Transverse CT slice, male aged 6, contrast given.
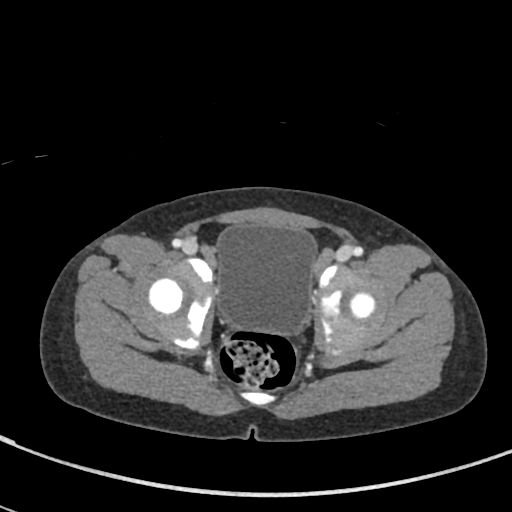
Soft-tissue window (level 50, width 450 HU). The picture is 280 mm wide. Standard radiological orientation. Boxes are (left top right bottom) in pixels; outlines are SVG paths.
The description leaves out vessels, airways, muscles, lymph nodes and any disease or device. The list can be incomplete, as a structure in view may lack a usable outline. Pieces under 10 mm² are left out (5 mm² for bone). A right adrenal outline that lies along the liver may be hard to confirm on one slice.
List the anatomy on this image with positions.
[{"structure": "right femoral head", "location": ["(149 279 182 312)"], "area": "2.7 cm²"},
{"structure": "rectum", "location": ["outline M236 330L261 331L287 337L298 353L293 382L278 391L243 388L230 382L219 370L216 358L219 346Z"], "area": "12.5 cm²"},
{"structure": "urinary bladder", "location": ["outline M235 224L294 227L313 237L315 252L311 265L309 311L297 332L245 329L220 312L218 239L223 231Z"], "area": "28.4 cm²"},
{"structure": "left femoral head", "location": ["(349 291 375 318)"], "area": "1.7 cm²"},
{"structure": "other bones", "location": ["(174 338 198 348)", "outline M208 297L210 298V303L203 319L201 330L199 334L196 336L188 326L190 323L188 319V313L191 305L195 301L201 306H203Z", "(189 258 211 281)", "(243 392 273 403)", "(320 266 336 286)", "(322 291 340 314)"]},
{"structure": "skin surface", "location": ["outline M248 186L307 190L351 200L392 219L427 244L464 282L481 314L487 359L483 381L473 398L450 415L410 427L359 437L285 444L247 439H199L152 431L98 417L61 399L44 375L39 335L50 291L69 260L91 241L146 208L199 192Z"]}]